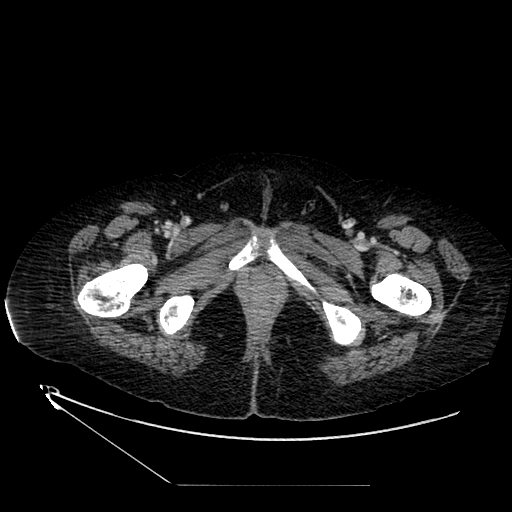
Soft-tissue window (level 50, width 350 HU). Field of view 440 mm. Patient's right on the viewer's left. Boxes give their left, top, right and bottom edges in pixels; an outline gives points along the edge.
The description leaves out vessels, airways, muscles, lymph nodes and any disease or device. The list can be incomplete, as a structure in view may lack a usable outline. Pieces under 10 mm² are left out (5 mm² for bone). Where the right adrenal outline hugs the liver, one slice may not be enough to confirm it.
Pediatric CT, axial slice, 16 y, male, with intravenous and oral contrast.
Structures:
| Organ or tissue | Where |
|---|---|
| Upper right femur | left=78, top=264, right=148, bottom=316 |
| Prostate gland | left=248, top=271, right=275, bottom=298 |
| Rectum | left=250, top=299, right=271, bottom=317 |
| Upper left femur | left=372, top=274, right=431, bottom=315 |
| Remaining bones | left=159, top=295, right=193, bottom=334; outline (254, 237) (257, 240) (257, 246) (252, 250) (254, 254) (253, 259) (238, 269) (231, 269) (229, 267) (230, 261); outline (271, 240) (273, 240) (281, 252) (302, 273) (309, 286) (303, 285) (295, 279) (289, 277) (270, 259) (268, 250) (271, 245); left=323, top=302, right=362, bottom=344 |
| Body surface (skin) | outline (237, 152) (277, 152) (322, 160) (354, 178) (384, 180) (434, 196) (484, 226) (511, 255) (509, 295) (499, 333) (487, 361) (450, 383) (360, 415) (328, 421) (288, 421) (255, 416) (211, 419) (135, 397) (72, 365) (45, 359) (18, 341) (6, 311) (6, 287) (20, 253) (43, 224) (73, 202) (109, 186) (155, 174) (181, 174) (212, 158) |